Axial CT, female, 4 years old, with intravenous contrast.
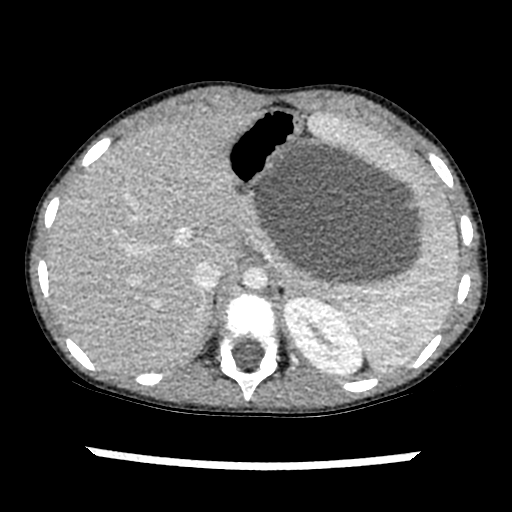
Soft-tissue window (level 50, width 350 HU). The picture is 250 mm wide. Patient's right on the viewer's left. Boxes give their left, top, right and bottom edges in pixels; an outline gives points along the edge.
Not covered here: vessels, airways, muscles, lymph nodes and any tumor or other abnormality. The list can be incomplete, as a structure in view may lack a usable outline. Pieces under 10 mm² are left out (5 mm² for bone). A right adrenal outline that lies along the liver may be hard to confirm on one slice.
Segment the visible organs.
- Spinal canal: left=231, top=339, right=263, bottom=367
- Liver: outline (250, 110) (256, 113) (232, 135) (224, 151) (232, 211) (244, 251) (238, 263) (219, 279) (212, 291) (209, 320) (199, 343) (184, 362) (161, 372) (123, 374) (102, 367) (66, 329) (54, 303) (48, 274) (48, 241) (68, 188) (122, 137) (140, 126) (169, 119)
- Spleen: outline (315, 110) (341, 114) (400, 144) (435, 179) (453, 213) (458, 240) (458, 273) (451, 307) (438, 330) (417, 355) (405, 367) (384, 378) (374, 373) (356, 331) (340, 308) (348, 294) (339, 287) (318, 282) (289, 262) (269, 242) (254, 213) (254, 188) (276, 157) (295, 140) (316, 137) (307, 127) (308, 118)
- Stomach: outline (270, 107) (285, 107) (298, 111) (305, 119) (305, 126) (273, 157) (255, 182) (251, 193) (247, 196) (235, 196) (232, 194) (226, 159) (228, 146) (237, 133) (260, 111)
- Pancreas: outline (242, 197) (250, 200) (251, 212) (267, 243) (287, 263) (309, 279) (322, 286) (343, 291) (345, 298) (341, 302) (331, 302) (294, 287) (248, 242) (241, 229) (234, 207) (235, 200)
- Left adrenal gland: outline (274, 272) (277, 273) (288, 286) (302, 294) (299, 296) (288, 297) (282, 303) (283, 287) (278, 282)
- Left kidney: outline (300, 297) (323, 301) (344, 316) (362, 351) (363, 362) (356, 372) (350, 375) (324, 373) (318, 370) (297, 347) (284, 319) (283, 308) (289, 300)
- Bones: left=37, top=260, right=48, bottom=296; left=44, top=198, right=59, bottom=227; left=66, top=339, right=94, bottom=370; left=82, top=138, right=109, bottom=166; left=136, top=373, right=161, bottom=385; outline (242, 294) (254, 295) (270, 304) (273, 313) (273, 329) (270, 336) (274, 339) (276, 345) (276, 366) (269, 375) (256, 385) (249, 399) (244, 397) (244, 392) (238, 382) (227, 375) (221, 366) (221, 346) (226, 339) (230, 341) (228, 343) (231, 346) (230, 352) (236, 369) (245, 374) (254, 373) (260, 368) (260, 363) (266, 352) (265, 346) (267, 344) (250, 331) (234, 336) (234, 333) (227, 327) (229, 305) (232, 300); left=343, top=378, right=377, bottom=392; outline (437, 335) (439, 335) (441, 338) (431, 355) (419, 366) (414, 367) (412, 365) (421, 352); left=429, top=154, right=452, bottom=187; left=457, top=274, right=470, bottom=303; left=460, top=215, right=473, bottom=244
- Skin surface: outline (211, 80) (267, 88) (343, 84) (369, 90) (415, 117) (446, 148) (465, 178) (479, 212) (485, 236) (488, 283) (485, 303) (475, 326) (460, 346) (425, 379) (395, 395) (338, 414) (201, 415) (159, 409) (109, 395) (76, 375) (53, 349) (34, 314) (25, 279) (28, 233) (44, 191) (74, 152) (121, 111) (168, 88)